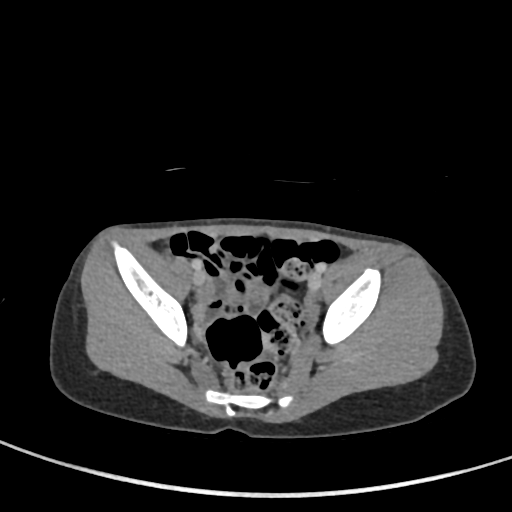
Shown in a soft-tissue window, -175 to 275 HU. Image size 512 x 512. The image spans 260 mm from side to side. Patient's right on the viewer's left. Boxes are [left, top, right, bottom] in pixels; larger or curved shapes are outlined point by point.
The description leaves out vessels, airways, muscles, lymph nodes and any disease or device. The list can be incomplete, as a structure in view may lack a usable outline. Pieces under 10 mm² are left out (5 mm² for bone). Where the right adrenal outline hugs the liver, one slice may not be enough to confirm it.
CT, axial slice, 4-year-old female, contrast given.
Structures:
Small intestine: outline 190,229 208,233 268,235 278,276 267,304 253,315 246,312 226,314 198,323 191,309 196,302 196,291 206,280 203,262 200,258 175,256 168,239 174,233; 17.6 cm²
Large intestine: [161, 240, 170, 253]; outline 275,237 296,240 330,238 338,245 340,254 331,263 316,263 307,278 302,302 306,320 298,332 296,343 286,354 282,357 259,357 234,369 222,367 206,348 205,327 223,316 244,313 255,316 268,305 280,276 271,250 271,240; 20.0 cm²
Rectum: [225, 359, 277, 393]; 3.6 cm²
Bones: outline 114,244 125,248 147,274 180,305 186,323 186,338 183,345 178,345 169,338 132,295 119,271; outline 209,390 221,394 227,394 230,396 262,396 268,399 269,401 260,407 246,407 233,402 228,402 227,405 234,412 233,415 229,415 226,411 226,405 224,403 216,403 209,401 207,399 206,393; [279, 396, 291, 406]; outline 368,268 377,270 380,277 375,305 368,316 349,335 336,343 329,343 323,334 324,320 329,307
Skin surface: outline 212,218 308,222 385,236 408,245 442,276 463,312 475,356 470,386 452,403 417,421 367,433 317,439 258,439 231,432 192,433 164,429 112,417 66,397 55,384 50,370 50,333 60,291 83,248 99,232 118,224 192,222